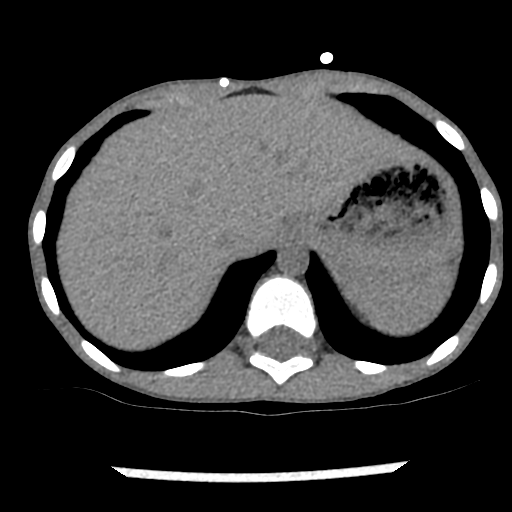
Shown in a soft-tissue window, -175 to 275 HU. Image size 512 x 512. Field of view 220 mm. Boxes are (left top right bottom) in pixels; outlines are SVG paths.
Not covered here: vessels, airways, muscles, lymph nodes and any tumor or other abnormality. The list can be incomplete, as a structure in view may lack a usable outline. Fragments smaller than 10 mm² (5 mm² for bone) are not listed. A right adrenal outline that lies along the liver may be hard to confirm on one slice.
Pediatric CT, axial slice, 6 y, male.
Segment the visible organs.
Vertebral canal at (262 325 301 361). The right lung is at outline M136 110L147 113L122 123L106 135L81 168L65 196L55 236L59 282L73 315L83 329L102 344L122 352L132 354L153 350L187 332L200 321L224 275L234 263L270 251L275 254L273 262L254 284L243 320L229 342L206 359L166 369L125 367L84 338L60 308L42 247L46 213L54 187L71 166L80 147L114 117Z. The left lung is at outline M344 94L390 96L426 120L461 153L475 179L489 223V258L473 308L461 326L433 350L402 363L355 359L337 351L326 340L306 280L311 253L317 257L349 313L362 326L388 338L415 336L434 323L456 287L465 245L462 200L454 176L433 155L342 100L340 97Z. Liver: outline M245 96L305 98L330 104L373 126L417 156L413 161H389L368 169L324 209L280 215L277 230L266 242L220 260L196 315L173 334L138 348L110 343L81 318L62 273L59 246L74 186L103 146L125 128L187 106Z. Spleen: outline M447 266L453 272V282L444 304L428 324L409 333H386L373 326L355 308L341 287L342 281L347 277L378 285H392L425 276Z. Stomach: outline M421 154L449 174L457 192L461 245L448 262L413 277L381 283L343 273L320 249L299 240L296 229L302 214L330 208L367 172L386 164H410L416 162Z. The bone is at (33 211 45 243); (41 278 58 314); (52 147 74 179); (81 341 118 371); (165 363 203 376); outline M277 277L287 278L295 282L307 295L315 323L310 336L307 337L283 323L274 325L256 336L249 330L247 325L248 316L256 292L268 280Z; outline M256 353L269 357L280 363L287 361L293 357L301 356L309 358L312 361V364L304 370L293 373L283 382L278 383L265 370L253 365L250 362V357Z; (355 361 385 374); (427 336 458 365); (436 121 463 149); (480 264 496 302); (481 188 496 219). The body surface (skin) is at outline M309 68L325 72L348 70L380 80L414 98L444 118L461 135L489 181L499 208V281L489 306L461 350L446 365L418 381L381 395L343 403H180L145 395L95 369L78 354L50 316L36 279L32 220L58 155L109 110L129 96L156 84L210 78L225 86L230 80L270 78Z.